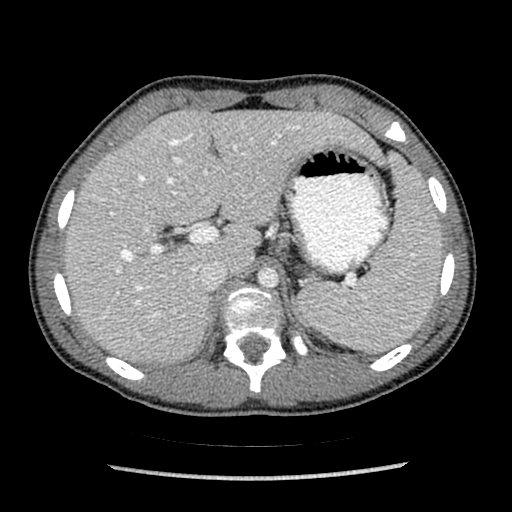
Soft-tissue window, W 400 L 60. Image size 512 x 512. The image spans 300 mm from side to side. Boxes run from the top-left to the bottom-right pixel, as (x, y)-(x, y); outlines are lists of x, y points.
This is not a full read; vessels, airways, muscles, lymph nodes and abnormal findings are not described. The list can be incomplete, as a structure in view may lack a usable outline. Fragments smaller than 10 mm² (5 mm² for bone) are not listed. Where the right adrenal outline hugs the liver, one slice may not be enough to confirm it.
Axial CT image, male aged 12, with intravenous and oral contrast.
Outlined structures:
| Organ or tissue | Where |
|---|---|
| Liver | outline (254, 109) (340, 114) (373, 139) (385, 157) (386, 166) (382, 167) (353, 149) (341, 146) (323, 146) (302, 155) (289, 172) (275, 215) (259, 228) (262, 241) (255, 248) (251, 264) (237, 271) (215, 261) (199, 268) (199, 279) (209, 292) (210, 311) (205, 331) (193, 352) (176, 361) (151, 364) (133, 363) (112, 355) (86, 330) (68, 284) (66, 237) (82, 184) (103, 157) (163, 114) (179, 110) (223, 112) |
| Spinal canal | outline (251, 335) (260, 336) (264, 338) (267, 342) (266, 350) (256, 359) (248, 357) (240, 347) (240, 342) (244, 338) |
| Stomach | outline (326, 147) (349, 150) (369, 162) (385, 183) (391, 212) (386, 238) (361, 268) (342, 275) (321, 273) (304, 262) (296, 245) (284, 198) (288, 179) (297, 162) (305, 155) |
| Left adrenal gland | outline (292, 292) (294, 294) (293, 302) (296, 310) (307, 327) (303, 326) (297, 320) (292, 311) (290, 301) (290, 296) |
| Spleen | outline (388, 150) (402, 155) (421, 175) (429, 190) (441, 233) (442, 268) (435, 297) (415, 333) (391, 349) (369, 354) (336, 343) (313, 330) (300, 314) (295, 297) (302, 287) (317, 280) (352, 284) (370, 268) (371, 258) (388, 238) (394, 220) (395, 194) |
| Bones | outline (56, 274) (61, 275) (66, 285) (70, 299) (70, 312) (68, 314) (62, 309) (55, 292) (54, 278); outline (71, 190) (74, 194) (72, 208) (67, 222) (61, 228) (57, 219) (58, 212) (66, 194); outline (107, 358) (120, 359) (141, 372) (143, 376) (136, 380) (126, 378) (114, 371) (108, 365) (106, 361); outline (256, 290) (267, 290) (279, 304) (281, 321) (275, 335) (285, 354) (285, 357) (263, 373) (260, 379) (260, 389) (257, 392) (250, 389) (250, 377) (247, 372) (224, 355) (227, 346) (226, 337) (230, 333) (226, 318) (228, 300) (238, 292) with a hole (248, 332) (258, 333) (271, 341) (269, 349) (263, 355) (263, 361) (259, 365) (245, 363) (243, 354) (236, 344) (236, 341); (294, 336)-(306, 354); outline (404, 344) (410, 345) (411, 347) (409, 352) (390, 368) (386, 370) (376, 370) (371, 367) (371, 365) (376, 360) (393, 349); (385, 122)-(405, 141); outline (432, 177) (438, 181) (445, 194) (446, 207) (445, 211) (443, 212) (440, 211) (433, 202) (430, 193) (428, 180); outline (449, 254) (451, 254) (454, 261) (454, 271) (450, 286) (448, 290) (443, 294) (441, 292) (440, 281) (444, 261) |
| Skin surface | outline (305, 73) (349, 78) (389, 100) (420, 130) (455, 180) (471, 225) (477, 271) (469, 317) (449, 352) (420, 377) (376, 399) (340, 411) (290, 417) (199, 417) (169, 413) (132, 401) (66, 365) (52, 350) (38, 325) (30, 297) (28, 259) (42, 203) (68, 157) (121, 102) (141, 87) (161, 78) (199, 74) (259, 80) |